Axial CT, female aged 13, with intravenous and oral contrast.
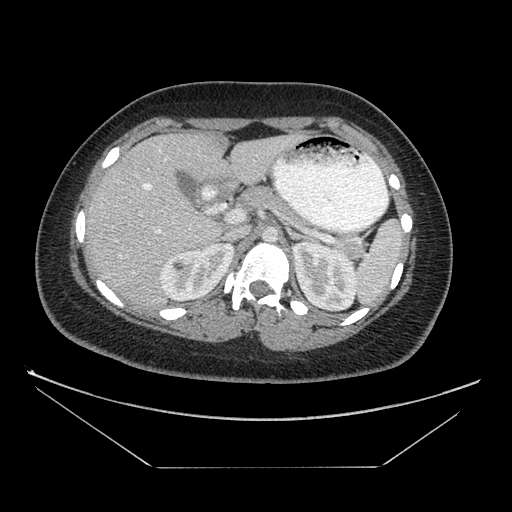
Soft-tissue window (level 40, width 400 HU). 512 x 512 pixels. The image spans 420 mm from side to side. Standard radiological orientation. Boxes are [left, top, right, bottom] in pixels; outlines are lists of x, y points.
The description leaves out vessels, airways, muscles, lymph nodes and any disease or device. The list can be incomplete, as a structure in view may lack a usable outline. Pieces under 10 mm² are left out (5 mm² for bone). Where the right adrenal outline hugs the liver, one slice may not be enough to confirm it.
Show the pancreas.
Outline 256,186 262,186 271,190 307,227 304,227 294,222 280,211 270,206 265,206 255,211 248,211 243,207 238,200 239,196 247,188; outline 352,235 359,236 363,241 363,253 360,257 356,259 350,257 335,244 335,241 338,237; 10.5 cm².
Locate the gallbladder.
Outline 179,170 185,171 196,181 198,187 197,196 199,201 199,207 194,206 179,189 174,177 175,173; 3.8 cm².
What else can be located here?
Spinal canal: outline 257,280 263,280 268,285 267,292 261,296 255,296 250,292 250,283
Liver: outline 171,133 224,136 227,143 222,160 229,157 239,142 282,135 307,135 280,151 252,185 234,177 199,181 185,167 173,171 173,182 182,196 206,218 219,222 224,230 217,241 176,251 163,261 157,283 167,302 156,311 143,312 121,299 96,271 87,248 86,221 94,191 109,169 140,142; 120.5 cm²
Spleen: outline 392,218 396,218 400,226 401,245 399,255 383,291 371,303 362,305 357,297 357,268 370,250 380,226; 16.3 cm²
Stomach: outline 207,180 236,180 239,181 240,184 232,194 222,193 210,199 204,200 200,195 200,185 202,182; outline 319,134 341,138 362,149 383,174 388,192 387,207 380,218 363,231 340,234 317,228 292,209 274,189 268,172 274,161 293,145; 62.8 cm²
Duodenum: outline 225,194 229,194 233,198 233,205 227,211 217,217 208,217 204,213 202,206 206,202; 3.6 cm²
Left adrenal gland: outline 285,225 289,226 302,235 313,238 318,241 315,242 301,238 295,239 289,235 284,226; 1.3 cm²
Right kidney: outline 226,243 233,246 233,254 229,265 218,283 205,295 196,299 175,300 163,291 160,286 160,274 169,258 180,252; 20.2 cm²
Left kidney: outline 304,241 331,248 350,261 354,273 355,294 352,303 347,308 341,310 323,309 313,304 303,292 296,275 293,247; 22.5 cm²
Bones: outline 80,212 83,212 85,218 84,236 81,241 78,239 75,227 76,220; outline 97,280 102,282 117,297 122,303 120,306 110,301 100,291 96,283; outline 114,148 118,149 118,157 113,163 104,167 102,164 106,156; outline 180,307 185,310 185,312 175,319 166,319 160,314 160,312 163,309; outline 261,243 278,247 288,261 287,280 282,284 279,291 278,302 282,307 278,311 275,305 270,306 257,302 267,295 277,295 278,293 265,280 256,279 248,286 254,298 248,299 243,297 240,300 239,307 234,309 232,307 234,287 232,285 229,291 225,292 224,285 226,279 230,273 233,274 234,279 236,278 247,254; outline 293,301 301,302 307,308 306,312 301,315 297,314 290,305; outline 362,308 368,309 362,317 350,324 342,325 342,322 346,318; [389, 174, 399, 189]; outline 399,263 402,265 401,275 396,285 392,288 391,278 395,267; outline 404,214 408,215 411,219 411,227 408,231 405,231 401,226 401,217
Skin surface: outline 211,80 311,82 342,88 364,98 386,114 418,151 445,206 453,261 449,287 439,314 422,345 403,363 373,375 305,385 194,381 129,367 78,345 52,324 38,294 34,258 40,221 64,167 102,123 137,98 168,86